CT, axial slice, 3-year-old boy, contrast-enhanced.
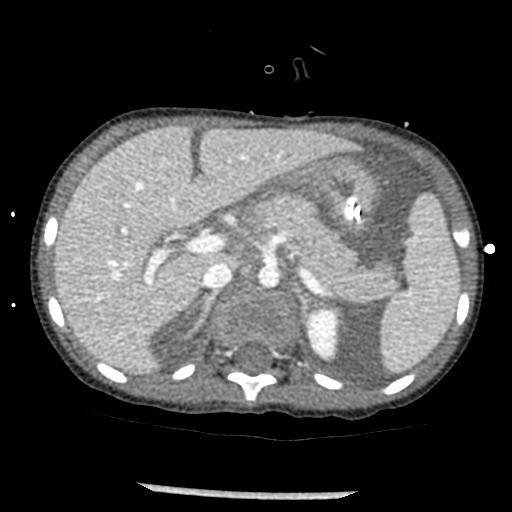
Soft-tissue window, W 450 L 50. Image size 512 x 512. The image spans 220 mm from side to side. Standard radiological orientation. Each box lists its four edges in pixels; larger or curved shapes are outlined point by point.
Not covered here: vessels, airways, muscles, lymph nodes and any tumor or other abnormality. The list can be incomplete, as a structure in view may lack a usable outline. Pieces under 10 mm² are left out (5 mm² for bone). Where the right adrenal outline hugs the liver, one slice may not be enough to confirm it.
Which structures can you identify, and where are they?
Spinal canal at left=234, top=343, right=269, bottom=374. Liver: outline (174, 126) (190, 130) (192, 179) (201, 173) (201, 139) (203, 133) (211, 128) (312, 131) (343, 138) (363, 149) (338, 151) (306, 161) (269, 179) (237, 203) (220, 206) (198, 221) (162, 232) (148, 248) (141, 267) (141, 280) (148, 286) (153, 284) (161, 266) (175, 256) (227, 253) (234, 242) (243, 244) (243, 254) (234, 270) (225, 263) (212, 263) (202, 271) (193, 300) (160, 325) (149, 339) (150, 352) (159, 363) (158, 371) (135, 374) (95, 356) (73, 332) (56, 288) (55, 247) (69, 201) (91, 168) (127, 140) (149, 130). Spleen: outline (422, 192) (432, 194) (443, 213) (459, 270) (459, 293) (449, 325) (430, 352) (403, 371) (389, 372) (380, 353) (381, 321) (390, 297) (408, 287) (404, 258) (410, 213). The stomach is at outline (341, 157) (354, 158) (369, 167) (377, 176) (381, 187) (381, 198) (375, 215) (366, 226) (357, 231) (344, 229) (317, 192) (303, 185) (291, 185) (285, 179) (295, 169) (311, 162). Pancreas at outline (281, 192) (294, 192) (311, 200) (317, 207) (319, 218) (356, 252) (358, 267) (372, 268) (378, 261) (393, 262) (395, 279) (399, 282) (397, 288) (389, 295) (369, 302) (349, 301) (329, 290) (304, 266) (300, 249) (293, 238) (279, 227) (262, 226) (252, 213) (256, 203). Right adrenal gland: outline (213, 289) (218, 291) (203, 322) (194, 334) (183, 339) (189, 329) (196, 322) (202, 310) (203, 304) (202, 303) (197, 306) (182, 322) (178, 322) (198, 299) (209, 293). Left adrenal gland at outline (300, 291) (305, 292) (311, 297) (322, 302) (321, 305) (318, 305) (308, 300) (307, 301) (307, 313) (304, 326) (300, 316) (301, 304) (296, 294). Left kidney: left=306, top=309, right=337, bottom=360. Skeleton at left=44, top=218, right=57, bottom=245; left=48, top=297, right=64, bottom=326; left=97, top=363, right=126, bottom=382; left=173, top=364, right=194, bottom=379; outline (233, 372) (241, 372) (251, 377) (260, 374) (269, 374) (275, 379) (275, 382) (263, 386) (255, 395) (255, 398) (249, 400) (246, 398) (243, 388) (237, 382) (228, 379) (229, 374); left=314, top=374, right=341, bottom=389; left=384, top=374, right=413, bottom=394; left=453, top=230, right=469, bottom=246; left=457, top=293, right=468, bottom=323. The outer skin contour is at outline (164, 106) (274, 115) (324, 113) (370, 118) (409, 129) (438, 148) (452, 164) (468, 192) (486, 245) (477, 320) (465, 348) (448, 372) (417, 399) (354, 420) (276, 413) (176, 413) (116, 399) (79, 379) (49, 341) (32, 298) (30, 250) (38, 210) (59, 166) (91, 132) (126, 112).